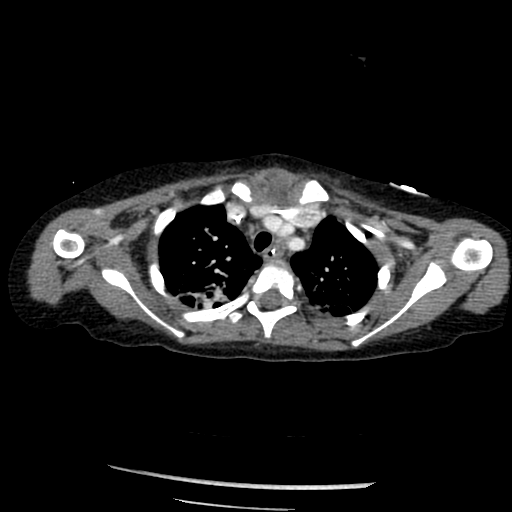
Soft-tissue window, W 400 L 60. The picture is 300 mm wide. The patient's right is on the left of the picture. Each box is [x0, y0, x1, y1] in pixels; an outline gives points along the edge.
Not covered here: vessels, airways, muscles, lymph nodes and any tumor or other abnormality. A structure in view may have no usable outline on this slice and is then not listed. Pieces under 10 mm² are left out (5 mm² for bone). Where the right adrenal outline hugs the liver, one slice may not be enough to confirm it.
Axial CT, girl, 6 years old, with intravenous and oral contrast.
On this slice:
- Spinal canal: [260, 289, 283, 309]
- Right lung: outline 218,204 223,206 227,220 242,232 254,249 259,265 235,297 215,291 186,303 170,292 165,284 159,266 159,239 181,211 195,205
- Left lung: outline 327,216 333,216 340,222 369,250 377,264 376,286 370,298 357,310 339,316 310,302 291,264 292,257 309,245 315,228
- Esophagus: [262, 243, 282, 260]
- Skeleton: [53, 229, 84, 258]; outline 105,269 115,270 121,273 129,283 132,291 139,301 163,323 181,332 183,335 180,337 176,335 168,327 148,314 130,293 119,286 113,285 108,282 102,275 102,271; [150, 264, 164, 294]; [154, 209, 175, 233]; outline 246,294 246,300 230,312 231,314 235,312 241,315 234,322 232,321 229,314 223,318 218,318 210,321 188,321 184,317 184,315 189,312 200,311 208,308 218,308; [202, 190, 224, 203]; [232, 183, 251, 201]; outline 251,301 254,302 257,309 260,312 273,312 286,306 294,306 296,309 295,311 278,319 273,325 269,336 267,337 261,322 247,308 248,304; [253, 266, 293, 299]; [299, 180, 328, 204]; [346, 222, 365, 242]; [347, 312, 365, 326]; outline 432,262 439,266 443,272 445,281 439,287 430,290 417,299 393,321 368,336 357,345 354,345 352,343 353,341 366,336 380,327 404,307 410,299 416,284 425,275 428,267; [378, 265, 389, 288]; [452, 239, 492, 270]
- Outer skin contour: outline 270,153 296,156 363,178 408,186 482,212 509,228 510,300 501,320 488,331 465,335 438,349 419,353 357,361 258,361 198,357 155,346 127,347 97,339 71,324 49,329 33,327 16,314 8,293 10,262 28,229 59,202 115,174 139,166 176,160 222,161